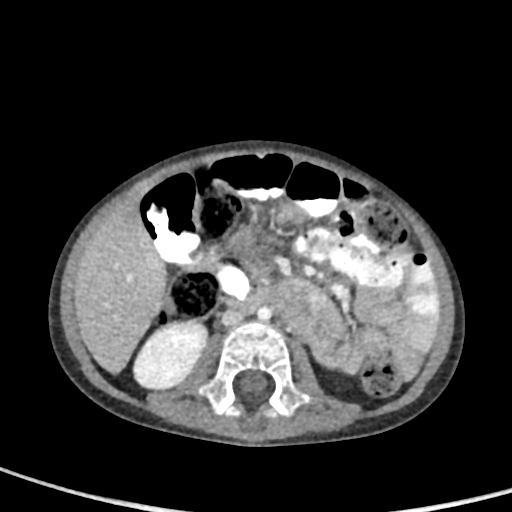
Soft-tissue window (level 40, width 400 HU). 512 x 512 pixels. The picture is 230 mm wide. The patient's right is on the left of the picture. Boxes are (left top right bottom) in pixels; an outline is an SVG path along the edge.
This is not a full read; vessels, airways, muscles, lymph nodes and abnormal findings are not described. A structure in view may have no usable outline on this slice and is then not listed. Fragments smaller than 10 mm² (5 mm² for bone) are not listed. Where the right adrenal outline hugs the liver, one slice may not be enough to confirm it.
Transverse CT slice, 3 y, female.
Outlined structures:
Liver: outline M128 200L163 261L166 285L160 305L130 358L118 373L112 374L96 361L82 336L75 308L74 279L80 257L94 231Z; 21.5 cm²
Duodenum: outline M260 288L267 290L268 293L264 302L254 313L243 314L237 310L231 309L226 306V302L229 300L239 302L244 301Z; 1.2 cm²
Small intestine: outline M251 152L286 153L361 182L373 193L361 202L358 209L361 226L369 239L387 250L414 245L429 256L437 285L439 316L431 347L410 382L404 380L397 362L384 352L364 356L355 375L321 367L307 344L276 314L266 287L256 288L242 300H225L220 278L208 267L188 264L168 274L161 254L136 215L133 199L159 179L188 168L195 183L193 216L197 231L205 241L219 242L239 224L244 204L235 190L206 165L225 155Z; 75.6 cm²
Large intestine: outline M189 266L207 269L216 276L222 292L218 307L212 314L201 319L171 320L155 327L154 320L164 301L171 278L177 271Z; outline M197 166L206 167L218 179L226 183L241 202V214L236 225L225 237L219 240L210 241L205 239L198 228L195 213L197 190L194 174V168Z; (358 354 402 397); (360 197 410 249); 17.8 cm²
Right kidney: outline M181 321L200 323L208 332L205 344L192 370L180 383L170 389L152 390L143 387L132 374V366L138 352L156 330L167 324Z; 7.5 cm²
Bones: outline M253 323L270 328L280 336L287 352L291 383L307 397L303 404L277 418H271L267 414L276 383L265 369L244 368L233 377V413L217 412L212 403L198 392L204 383L216 376L227 338L239 327Z
Skin surface: outline M249 141L298 144L345 160L405 197L425 217L443 243L461 289L463 343L455 370L444 389L408 421L380 433L339 441L275 447L233 446L177 435L121 418L84 394L60 364L49 330L50 287L60 253L84 214L117 185L166 158L202 146Z